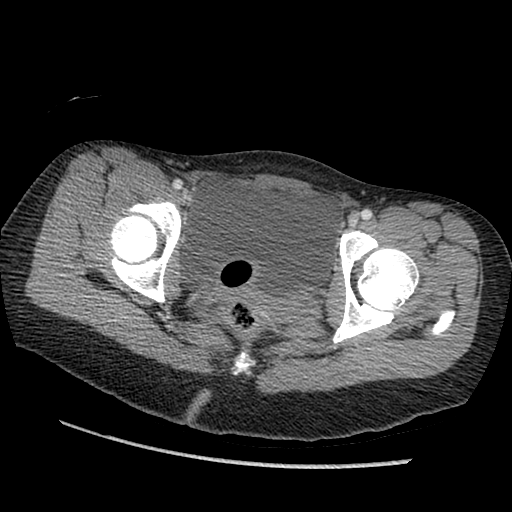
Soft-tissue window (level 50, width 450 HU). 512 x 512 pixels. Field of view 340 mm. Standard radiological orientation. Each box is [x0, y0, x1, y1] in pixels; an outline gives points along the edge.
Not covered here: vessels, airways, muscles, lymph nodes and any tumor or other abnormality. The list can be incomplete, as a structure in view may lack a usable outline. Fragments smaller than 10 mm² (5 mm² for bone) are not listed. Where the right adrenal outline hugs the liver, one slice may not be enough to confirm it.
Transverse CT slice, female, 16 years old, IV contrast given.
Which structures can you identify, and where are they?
The head of the right femur is at outline 128,216 140,216 146,219 152,225 156,235 156,243 153,252 144,259 134,262 128,262 119,257 113,250 110,242 110,234 113,226 119,220. The bladder is at outline 208,176 228,178 256,190 281,191 301,200 326,195 338,199 342,215 327,282 294,296 268,295 257,286 260,275 258,262 235,254 217,266 208,282 193,289 185,287 181,280 180,260 190,204 196,186. The uterus with cervix is at outline 232,258 246,258 255,263 256,275 253,283 254,288 260,294 278,299 293,298 297,302 298,308 288,315 273,317 259,305 247,299 215,296 213,291 217,283 217,275 220,267. The rectum is at outline 229,301 249,302 260,309 266,319 261,337 252,341 242,342 233,337 218,323 218,311. Head of the left femur at outline 385,249 398,250 407,255 414,262 418,272 418,282 413,292 394,310 380,309 369,304 362,296 358,286 358,280 365,272 364,264 366,260 374,253; outline 452,310 455,312 448,327 439,333 433,334 432,328 434,324 438,321 440,316. Remaining bones at outline 162,202 170,202 175,206 180,216 180,232 164,270 164,300 160,302 135,290 120,279 111,261 116,255 128,263 139,262 154,252 157,235 153,225 147,219 149,216 129,210 136,204; [236, 353, 248, 371]; outline 351,231 368,234 378,243 377,247 366,252 353,262 349,273 351,290 360,306 367,303 374,308 391,311 393,317 388,324 334,342 333,338 343,319 345,306 345,284 341,269 339,242 343,234. The body surface (skin) is at outline 92,140 130,142 178,154 221,154 246,150 289,152 321,162 363,182 434,194 471,208 495,229 510,250 511,257 510,296 495,344 475,386 455,407 424,415 386,431 329,441 274,441 214,435 148,415 25,349 14,337 1,296 1,226 31,184 58,155 76,144.